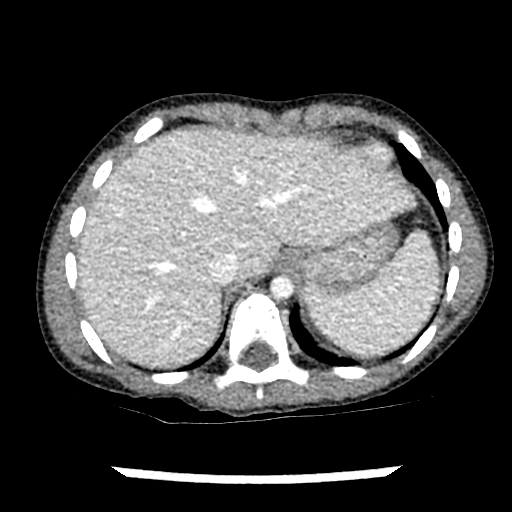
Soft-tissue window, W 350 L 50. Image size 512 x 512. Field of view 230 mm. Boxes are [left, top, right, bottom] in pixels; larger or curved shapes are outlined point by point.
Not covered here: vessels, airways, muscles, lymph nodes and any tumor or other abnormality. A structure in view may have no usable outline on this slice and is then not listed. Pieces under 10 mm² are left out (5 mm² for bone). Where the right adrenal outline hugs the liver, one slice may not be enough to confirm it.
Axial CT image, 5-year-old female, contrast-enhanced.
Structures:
- Liver: outline 186,129 313,139 351,146 355,149 358,163 368,172 383,174 390,171 404,180 413,193 415,206 328,245 282,244 275,251 267,272 254,279 239,276 239,261 233,252 223,251 212,256 205,269 218,284 222,302 212,342 201,354 182,365 148,368 112,351 92,326 80,290 80,246 88,212 113,173 153,140; area 93.0 cm²
- Vertebral canal: outline 257,341 268,344 273,349 276,356 274,363 265,367 260,372 244,365 241,360 247,352 250,345 253,342
- Esophagus: outline 286,248 295,248 300,251 301,267 299,272 297,273 279,273 275,272 272,269 272,265 276,257 280,252; area 1.3 cm²
- Stomach: outline 388,220 399,234 398,245 378,272 356,289 343,295 331,296 323,292 311,279 303,276 303,249 318,249 337,244; area 8.7 cm²
- Spleen: outline 418,228 423,228 429,236 440,270 437,297 423,326 402,346 378,357 356,355 337,346 313,321 304,295 304,282 309,280 330,298 351,294 373,279 404,244 407,236; area 19.4 cm²
- Heart: outline 371,140 380,140 386,143 392,152 392,162 390,166 384,171 371,171 367,169 358,159 359,148; area 1.8 cm²
- Left lung: outline 399,145 402,146 420,164 425,173 429,177 435,189 435,193 437,195 437,201 441,212 440,216 431,199 423,191 422,188 419,185 417,185 413,179 406,175 397,151 397,147; area 1.8 cm²
- Bone: [65, 253, 76, 288]; [69, 207, 85, 236]; [81, 320, 110, 362]; [93, 160, 111, 188]; [134, 118, 161, 142]; [152, 372, 187, 384]; outline 254,295 267,297 278,310 288,357 294,366 307,373 305,383 300,384 290,379 278,378 261,382 239,380 222,387 218,386 216,381 224,376 234,364 229,353 233,316 238,306 with a hole 260,336 278,353 279,361 258,373 237,364 235,360 246,344; [334, 367, 365, 378]; [399, 131, 420, 157]; outline 433,325 435,326 435,331 428,344 414,357 404,362 404,359 423,333; [436, 179, 450, 206]; [446, 266, 459, 300]; [449, 222, 462, 252]
- Body surface (skin): outline 204,92 267,100 326,93 362,94 399,108 443,147 468,180 483,209 493,247 493,271 486,296 475,316 436,360 403,385 373,399 338,407 238,417 201,411 169,399 134,398 112,393 78,379 55,359 38,320 36,277 42,237 58,196 92,148 130,113 168,96